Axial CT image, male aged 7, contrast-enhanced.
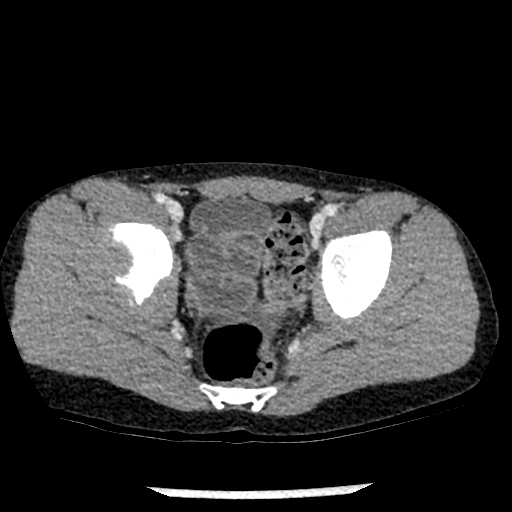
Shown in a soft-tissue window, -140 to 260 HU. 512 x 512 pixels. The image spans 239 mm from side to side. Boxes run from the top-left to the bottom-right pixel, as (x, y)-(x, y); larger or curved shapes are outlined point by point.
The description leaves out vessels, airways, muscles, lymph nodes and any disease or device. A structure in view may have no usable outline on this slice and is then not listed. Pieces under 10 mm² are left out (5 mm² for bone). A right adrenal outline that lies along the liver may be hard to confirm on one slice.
Structures:
Small intestine: outline (240, 197) (260, 202) (271, 211) (260, 249) (262, 303) (258, 315) (252, 320) (213, 322) (186, 305) (184, 248) (191, 234) (190, 217) (200, 202)
Rectum: outline (220, 323) (248, 323) (267, 334) (276, 361) (276, 371) (269, 382) (254, 387) (237, 387) (218, 383) (204, 374) (199, 356) (200, 343) (205, 333)
Large intestine: outline (280, 211) (290, 211) (298, 216) (307, 237) (309, 250) (305, 310) (301, 316) (292, 320) (276, 319) (262, 310) (264, 295) (261, 268) (264, 235) (272, 217)
Bones: outline (129, 222) (149, 224) (159, 229) (165, 235) (171, 249) (172, 264) (169, 273) (156, 283) (151, 293) (141, 302) (136, 301) (132, 291) (117, 280) (129, 271) (133, 259) (129, 250) (114, 238) (112, 229) (117, 224); outline (203, 385) (245, 389) (273, 388) (274, 393) (257, 410) (253, 408) (250, 402) (225, 402) (221, 407) (217, 407) (214, 405) (202, 389); outline (371, 231) (383, 231) (389, 237) (391, 260) (387, 278) (378, 295) (365, 309) (355, 316) (342, 317) (333, 310) (324, 293) (321, 279) (323, 253) (328, 244) (337, 238)
Skin surface: outline (193, 162) (289, 164) (372, 178) (406, 188) (443, 210) (475, 249) (489, 281) (497, 312) (495, 342) (474, 384) (460, 395) (430, 407) (366, 425) (313, 435) (188, 435) (148, 431) (75, 415) (51, 404) (36, 385) (22, 358) (1, 301) (1, 246) (32, 203) (64, 184) (111, 170)